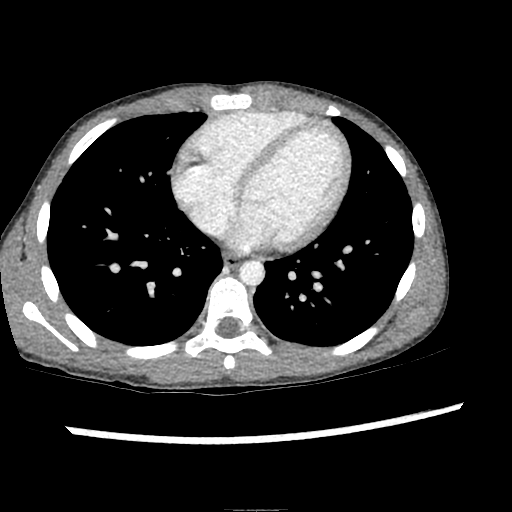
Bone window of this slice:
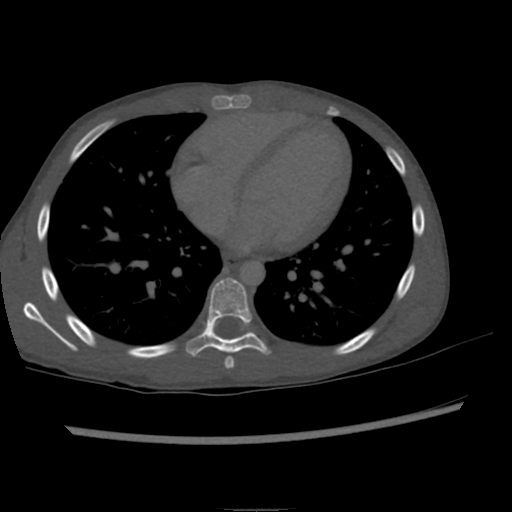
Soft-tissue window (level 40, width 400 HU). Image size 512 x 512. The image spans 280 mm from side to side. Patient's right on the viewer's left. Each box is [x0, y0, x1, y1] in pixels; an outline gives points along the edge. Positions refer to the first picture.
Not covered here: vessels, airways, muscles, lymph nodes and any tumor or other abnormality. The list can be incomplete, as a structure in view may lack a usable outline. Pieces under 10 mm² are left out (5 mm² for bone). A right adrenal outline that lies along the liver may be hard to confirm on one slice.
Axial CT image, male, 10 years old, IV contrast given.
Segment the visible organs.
| Label | Position |
|---|---|
| Vertebral canal | [216, 316, 239, 338] |
| Right lung | outline 179,112 200,112 205,118 178,147 165,175 169,178 177,208 219,249 221,270 209,284 195,320 180,335 153,345 131,345 91,329 66,302 48,258 50,205 72,165 107,130 133,118 with a hole 105,227 116,231 120,239 117,242 105,240 with a hole 134,259 145,259 148,266 144,270 129,266 with a hole 112,261 122,267 116,274 106,266 94,265 with a hole 176,266 182,269 177,278 171,274 with a hole 147,281 156,283 155,298 147,296 |
| Left lung | outline 336,117 352,122 368,134 383,149 401,177 411,201 413,248 387,308 366,329 334,345 309,345 275,335 256,312 254,295 266,277 265,263 291,256 310,244 315,249 318,246 315,240 332,223 342,205 352,173 352,152 343,131 333,121 with a hole 348,243 354,249 343,254 341,249 with a hole 340,258 346,267 343,271 333,264 with a hole 291,269 296,273 293,281 287,278 with a hole 313,269 323,276 320,280 324,288 319,293 309,289 314,281 309,273 |
| Heart | outline 244,111 296,111 320,117 342,134 350,154 347,185 327,226 307,243 272,259 240,255 210,238 183,212 172,190 172,166 184,142 211,119 |
| Esophagus | [222, 252, 241, 269] |
| Bone | outline 27,301 30,301 34,304 44,319 56,331 75,345 77,350 74,351 69,348 39,322 27,318 22,311 23,305; [36, 202, 49, 241]; [41, 266, 58, 301]; outline 66,314 71,314 76,317 91,331 95,338 95,346 89,346 73,332 66,322; outline 113,119 115,120 114,122 70,163 69,156 74,146 92,128 98,124; [127, 343, 175, 359]; outline 227,277 244,287 251,320 245,326 239,318 227,315 218,319 214,332 220,337 230,339 252,331 271,351 267,355 252,348 228,353 208,347 195,356 185,350 186,343 200,334 205,327 211,289 216,282; [211, 94, 251, 110]; [223, 356, 234, 368]; [326, 106, 339, 115]; outline 371,328 375,328 375,333 361,347 352,352 342,355 337,355 333,352 337,347; [386, 146, 406, 175]; outline 412,263 415,266 414,278 405,295 402,298 397,299 396,292 400,280; [412, 204, 425, 236] |
| Body surface (skin) | outline 255,81 298,84 343,98 379,118 407,147 433,196 447,254 447,300 432,331 408,350 386,361 317,383 291,387 163,392 120,383 85,381 28,360 16,344 1,301 1,229 22,202 63,134 88,112 137,92 180,83 238,84 |